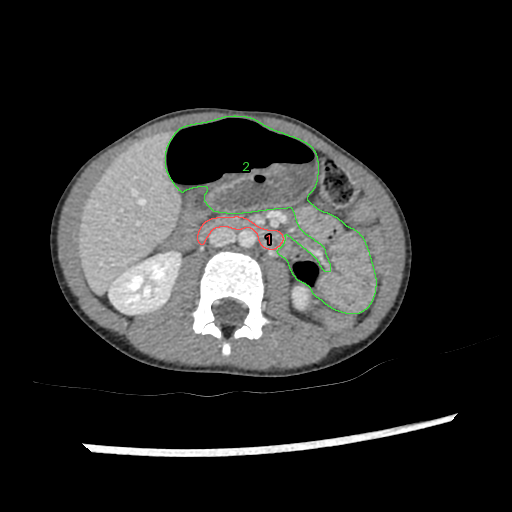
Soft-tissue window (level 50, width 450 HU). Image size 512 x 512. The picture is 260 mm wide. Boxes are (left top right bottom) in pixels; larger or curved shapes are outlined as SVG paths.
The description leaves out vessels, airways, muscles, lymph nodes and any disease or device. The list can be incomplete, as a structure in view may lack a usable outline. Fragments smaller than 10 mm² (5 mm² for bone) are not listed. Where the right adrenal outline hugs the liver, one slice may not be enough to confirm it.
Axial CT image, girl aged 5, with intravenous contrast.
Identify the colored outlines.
1: duodenum
2: small bowel
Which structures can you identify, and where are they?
Liver: outline M164 131L172 132L163 153L164 170L180 198L175 225L164 239L117 273L106 290L97 295L86 280L80 262L79 228L86 202L99 177L126 147Z
Right kidney: outline M170 249L180 251L182 258L168 300L161 307L148 313L130 314L119 311L108 297L112 281L133 264Z
Large bowel: outline M197 188L206 189L202 196V201L210 211V214L202 222L196 232L195 240L197 247L186 253L176 248H167L156 251L155 249L176 227L185 193Z; outline M313 304H318L330 310L349 314L356 319L355 323L345 331L340 333H334L322 324L309 317L308 314Z; outline M324 155L333 158L348 171L377 214L385 244V272L381 278L376 272L368 243L362 233L351 226L341 212L329 208L319 196V169Z
Small bowel: outline M234 115L253 118L313 148L318 174L307 199L363 237L376 278L375 293L366 309L359 313L335 310L292 274L287 261L276 251L283 244L285 234L310 252L325 271L330 270V264L324 248L299 228L290 207L242 213L218 212L204 201L205 186L181 192L174 185L165 168L166 147L174 133L186 125Z
Duodenum: outline M234 216L246 218L257 226L264 229L279 231L283 237L282 242L276 248L268 249L260 244L257 234L251 228L245 227L241 229H235L227 226H220L214 228L203 244H200L198 242L197 234L200 227L205 221L216 217Z
Left kidney: (291 284 312 311)
Bone: outline M220 252L246 255L259 266L263 285L261 315L267 321L262 325L261 335L256 339L234 336L235 332L245 324L249 308L243 301L231 296L218 298L210 306L214 317L213 323L220 332L218 338L209 333H196L193 329V313L200 299V282L208 262Z; (222 344 229 354)
Body surface (skin): outline M186 110H212L236 117L276 114L297 120L354 156L387 186L407 225L410 270L405 293L395 315L369 345L323 369L285 377L178 371L126 355L100 337L73 310L58 283L50 246L52 220L62 194L79 169L102 149L154 118Z